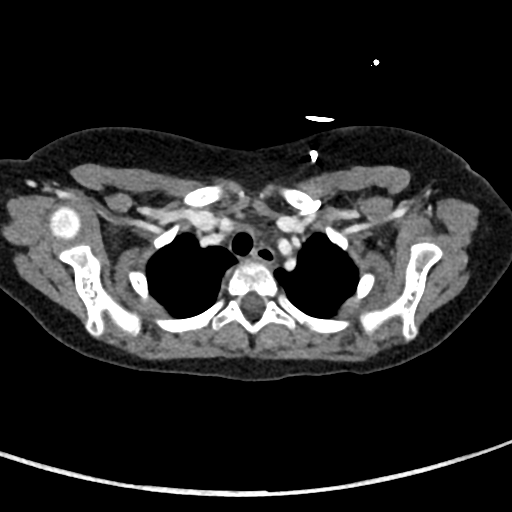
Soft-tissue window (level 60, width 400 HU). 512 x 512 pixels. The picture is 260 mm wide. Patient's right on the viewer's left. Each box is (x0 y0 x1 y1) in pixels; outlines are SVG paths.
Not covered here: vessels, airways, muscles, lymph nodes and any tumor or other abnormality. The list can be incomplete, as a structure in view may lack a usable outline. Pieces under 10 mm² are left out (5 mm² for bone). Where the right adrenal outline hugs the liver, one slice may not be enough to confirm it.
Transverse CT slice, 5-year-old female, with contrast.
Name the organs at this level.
Spinal canal, right lung, left lung and esophagus.
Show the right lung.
Outline M240 233L250 237L251 247L244 255L234 254L235 262L223 273L215 300L206 309L189 317H176L150 293L148 262L176 237L190 234L201 248L219 246L231 252L232 242Z.
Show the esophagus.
At (255 245 275 263).
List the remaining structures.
Spinal canal: (241 291 264 320)
Left lung: outline M316 233L323 234L345 252L357 268L355 290L329 317H315L299 309L288 298L276 276L281 270L290 272L295 268L304 243Z
Bones: (52 208 79 237); outline M81 245L88 246L91 254L99 262V282L102 289L117 305L138 319L139 329L136 333L122 328L107 309H103L100 312L103 328L99 334H94L87 328L88 311L75 288L74 268L60 258L62 252Z; (129 272 147 298); (154 226 178 247); outline M218 302L222 303L221 306L207 323L199 328L189 329L181 332H172L164 329L158 323V320H179L197 316Z; (184 187 219 205); outline M231 301H235L237 303L242 315L252 326L261 319L266 309V305L270 301H272L278 308L293 320L294 326L292 328L284 323L268 322L253 332L248 330L237 320L233 319L224 323L221 326H217L215 329L212 324L214 319L228 306Z; (229 264 276 296); outline M281 297L286 299L294 307L307 316L324 320L343 321L347 324L342 329L334 332H319L312 329L307 322H300L287 311L280 303Z; (284 190 313 210); (328 230 347 249); (357 274 373 298); outline M419 243L433 244L442 253L439 259L427 271L424 290L413 314L414 335L408 338L404 335V319L400 314L391 315L371 330H367L362 322V317L371 312L384 310L403 294L406 286V269L411 257V248L413 245Z
Skin surface: outline M355 125L391 126L427 136L460 156L510 202V271L454 332L414 359L371 373L299 376L267 381L139 371L99 361L69 348L1 293V158L22 157L67 134L99 127L145 128L218 145L259 147L294 140L323 128Z